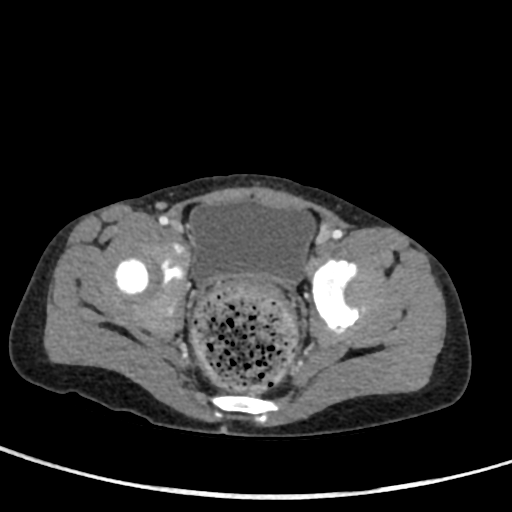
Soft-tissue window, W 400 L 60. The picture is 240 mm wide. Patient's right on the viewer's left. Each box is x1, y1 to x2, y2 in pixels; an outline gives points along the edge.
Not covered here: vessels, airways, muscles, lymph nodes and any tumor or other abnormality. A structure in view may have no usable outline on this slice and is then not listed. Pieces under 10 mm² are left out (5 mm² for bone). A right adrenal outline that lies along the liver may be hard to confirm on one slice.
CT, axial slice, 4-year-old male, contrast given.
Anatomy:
- Urinary bladder: outline [240, 199, 298, 207, 312, 215, 315, 231, 298, 283, 260, 275, 207, 281, 194, 278, 191, 270, 194, 242, 189, 225, 190, 212, 199, 204]
- Rectum: outline [242, 277, 259, 278, 279, 289, 288, 300, 297, 323, 297, 344, 287, 369, 274, 386, 257, 393, 230, 391, 215, 385, 201, 367, 190, 340, 192, 315, 201, 297, 222, 282]
- Right femoral head: x1=115 y1=259 x2=148 y2=294
- Other bones: x1=162 y1=261 x2=181 y2=282; x1=213 y1=396 x2=277 y2=414; x1=215 y1=412 x2=221 y2=418; x1=259 y1=416 x2=265 y2=420; x1=313 y1=260 x2=358 y2=332
- Skin surface: outline [236, 173, 279, 176, 329, 191, 391, 223, 435, 257, 455, 287, 470, 343, 469, 379, 463, 393, 451, 406, 416, 421, 349, 435, 283, 441, 225, 439, 160, 429, 137, 417, 83, 398, 43, 389, 18, 373, 9, 353, 12, 321, 42, 253, 63, 227, 91, 210, 119, 200, 197, 178]